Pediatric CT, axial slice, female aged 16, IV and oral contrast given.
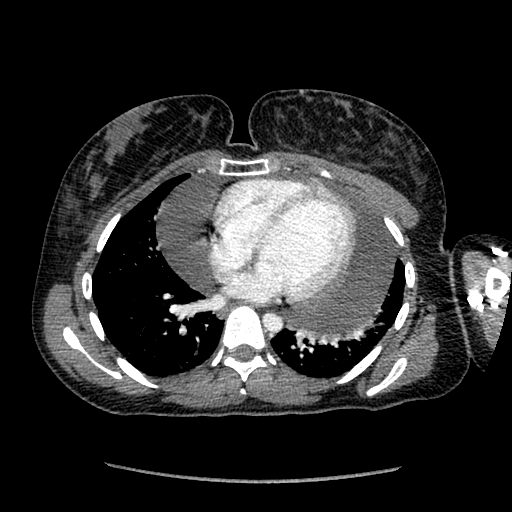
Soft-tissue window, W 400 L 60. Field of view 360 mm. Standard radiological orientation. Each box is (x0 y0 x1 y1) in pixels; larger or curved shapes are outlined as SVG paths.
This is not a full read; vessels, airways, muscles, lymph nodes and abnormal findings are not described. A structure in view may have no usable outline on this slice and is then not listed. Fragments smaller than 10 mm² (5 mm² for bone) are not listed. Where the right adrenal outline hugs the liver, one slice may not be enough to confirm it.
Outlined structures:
- Right breast: outline M188 94L213 96L229 107L233 117L229 140L165 164L121 196L101 217L82 246L69 249L59 245L51 231L52 208L62 179L83 145L107 123L133 108L162 98Z; about 63.8 cm² on this slice
- Right lung: outline M178 177L182 179L155 207L152 216L155 242L147 248L155 252L156 257L161 255L173 273L198 294L184 303L173 300L174 294L169 291L155 296L163 301L169 313L161 320L167 324L173 320L177 322L179 336L187 338L193 334L195 348L191 355L194 360L181 363L172 358L166 371L151 373L109 338L94 300L92 277L117 224L158 187Z; outline M198 314L206 316L207 320L202 325L206 331L208 330V327L211 322L217 320L221 323V331L217 343L213 350L204 358L200 353V336L195 330H189L186 324V321H189L191 318H194Z; about 57.2 cm² on this slice
- Heart: outline M274 173L314 178L341 194L354 213L356 240L349 263L328 289L298 303L262 305L235 299L221 290L206 264L202 232L210 201L222 186L241 178Z; about 83.1 cm² on this slice
- Esophagus: (219 301 236 315)
- Spinal canal: (232 345 253 360)
- Left breast: outline M282 89L342 93L376 104L398 117L422 140L435 161L445 193V206L441 213L436 216L422 213L396 187L355 167L307 153L259 149L253 143L248 128L250 112L260 97Z; about 63.4 cm² on this slice
- Left lung: outline M397 262L403 265L405 277L401 306L384 335L351 368L333 377H310L289 367L273 350L270 341L283 329L294 333L300 349L311 350L316 345L336 346L341 341L361 338L374 324L381 311Z; about 20.9 cm² on this slice
- Skeleton: outline M66 327H69L75 334L80 344L94 361L109 370L119 372L121 378L116 379L94 364L84 353L71 347L63 336V330Z; (81 273 91 298); outline M91 312L94 313L99 320L103 330V339H100L98 337L92 327L89 319V314Z; outline M117 214H119L118 220L111 230L103 247L98 251L96 249V246L100 234L110 220Z; outline M118 358L124 359L134 367L145 379L154 384L156 387H150L141 384L131 378L118 365Z; (212 348 223 365); (219 158 268 175); (222 306 264 350); outline M257 355L266 364L263 367H257L256 370L255 369L250 372L245 381L242 380L241 376L232 367L227 366L224 363V360L228 357H232L236 361L247 362L251 361Z; (267 354 275 364); (321 170 329 177); outline M377 346L381 347L379 353L365 369L346 382L338 383L340 379Z; outline M402 357L406 359V365L399 376L384 388L372 395H368L367 391L383 381L391 371L394 364Z; outline M385 218L390 219L399 229L404 240L402 245L398 243L388 229L384 221Z; outline M405 303L409 305V310L403 324L400 328L397 329L395 327V321L398 313Z; (405 262 415 287); (485 266 509 298)
- Outer skin contour: outline M294 88L356 96L386 109L407 124L424 142L439 169L445 193V237L449 242L472 234H491L511 241L510 296L488 359L470 369L454 388L443 395L384 409H336L293 415L168 417L111 413L77 396L48 367L32 330V297L44 233L60 182L73 157L94 133L120 114L146 102L184 94L214 96L229 106L233 131L242 139L248 133L250 112L262 96Z